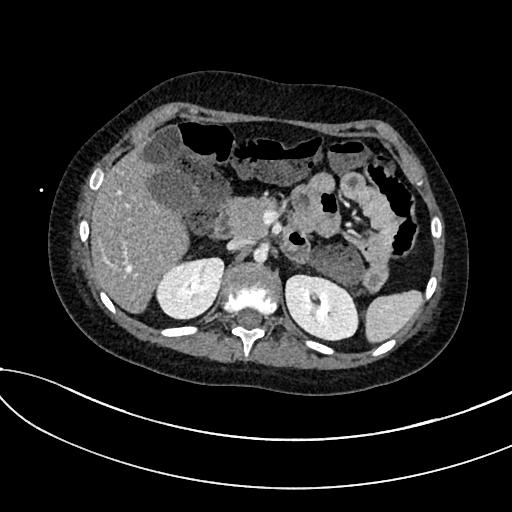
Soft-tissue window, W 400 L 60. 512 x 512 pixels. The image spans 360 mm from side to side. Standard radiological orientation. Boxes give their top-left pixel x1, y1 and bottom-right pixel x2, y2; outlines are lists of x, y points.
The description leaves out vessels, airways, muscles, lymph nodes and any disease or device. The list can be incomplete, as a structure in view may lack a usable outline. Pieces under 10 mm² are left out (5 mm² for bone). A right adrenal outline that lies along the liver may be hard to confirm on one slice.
Pediatric CT, axial slice, 12-year-old male, contrast given.
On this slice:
| Organ or tissue | Where |
|---|---|
| Liver | outline [143, 141, 137, 158, 143, 163, 161, 167, 144, 180, 143, 186, 156, 204, 181, 218, 190, 242, 181, 259, 158, 278, 145, 310, 132, 313, 110, 297, 96, 276, 91, 255, 91, 220, 106, 176]; about 49.8 cm² on this slice |
| Gallbladder | x1=139 y1=125 x2=181 y2=163; x1=145 y1=169 x2=198 y2=213; about 14.1 cm² on this slice |
| Right kidney | outline [212, 257, 222, 260, 223, 270, 217, 295, 211, 305, 202, 313, 190, 318, 177, 319, 168, 315, 162, 309, 156, 295, 156, 288, 162, 276, 166, 271, 182, 262]; about 15.6 cm² on this slice |
| Large intestine | outline [190, 120, 226, 124, 233, 130, 237, 142, 264, 137, 287, 147, 320, 135, 324, 140, 323, 155, 305, 179, 288, 187, 257, 179, 243, 180, 232, 167, 215, 163, 214, 166, 231, 184, 232, 194, 218, 205, 210, 231, 206, 235, 197, 235, 182, 217, 200, 204, 196, 190, 180, 170, 163, 167, 180, 155, 183, 137, 178, 124]; x1=309 y1=241 x2=364 y2=287; outline [352, 138, 361, 140, 374, 152, 381, 152, 390, 156, 395, 164, 395, 171, 392, 172, 386, 165, 382, 163, 368, 161, 361, 167, 350, 169, 341, 175, 335, 173, 328, 160, 328, 146, 333, 142]; about 57.2 cm² on this slice |
| Duodenum | outline [232, 197, 233, 201, 228, 216, 231, 225, 232, 236, 228, 239, 211, 239, 209, 237, 209, 234, 215, 226, 218, 209, 225, 200]; x1=281 y1=224 x2=311 y2=264; about 7.7 cm² on this slice |
| Pancreas | x1=230 y1=196 x2=278 y2=240; about 7.6 cm² on this slice |
| Spinal canal | x1=237 y1=308 x2=261 y2=329 |
| Left kidney | outline [296, 274, 325, 278, 342, 287, 350, 295, 358, 317, 357, 330, 352, 336, 339, 340, 321, 339, 305, 331, 294, 320, 286, 303, 285, 284]; about 18.4 cm² on this slice |
| Small intestine | outline [369, 162, 383, 165, 409, 188, 414, 197, 418, 223, 411, 251, 390, 262, 386, 279, 375, 293, 366, 291, 361, 285, 370, 264, 354, 244, 339, 233, 325, 238, 315, 231, 306, 233, 286, 221, 293, 209, 290, 192, 316, 173, 327, 172, 335, 180, 340, 227, 351, 237, 360, 239, 361, 233, 370, 226, 370, 218, 364, 215, 356, 202, 342, 193, 339, 181, 348, 172, 361, 173]; about 42.6 cm² on this slice |
| Left adrenal gland | x1=292 y1=262 x2=303 y2=269 |
| Spleen | x1=365 y1=289 x2=422 y2=343; about 10.3 cm² on this slice |
| Skeleton | x1=80 y1=222 x2=88 y2=240; x1=90 y1=169 x2=103 y2=189; x1=100 y1=293 x2=115 y2=311; x1=162 y1=326 x2=195 y2=336; outline [254, 287, 257, 289, 264, 290, 265, 294, 263, 299, 265, 300, 269, 298, 270, 302, 275, 304, 275, 308, 272, 311, 264, 313, 257, 308, 248, 305, 237, 310, 230, 310, 225, 307, 230, 294, 234, 299, 238, 295, 238, 292, 240, 290, 244, 288, 250, 290]; outline [239, 326, 248, 331, 258, 328, 263, 330, 264, 333, 261, 337, 256, 338, 252, 342, 247, 354, 244, 351, 244, 343, 242, 339, 232, 332, 234, 328]; x1=307 y1=341 x2=332 y2=353; x1=374 y1=340 x2=394 y2=355; x1=426 y1=278 x2=436 y2=297; x1=431 y1=218 x2=441 y2=237 |
| Outer skin contour | outline [202, 70, 238, 72, 284, 84, 331, 84, 358, 88, 394, 104, 417, 129, 441, 168, 461, 211, 469, 260, 465, 302, 457, 328, 442, 351, 424, 367, 392, 383, 337, 397, 296, 395, 237, 385, 202, 385, 165, 377, 119, 359, 90, 340, 69, 316, 56, 292, 48, 258, 50, 212, 64, 172, 83, 144, 137, 98, 170, 78] |